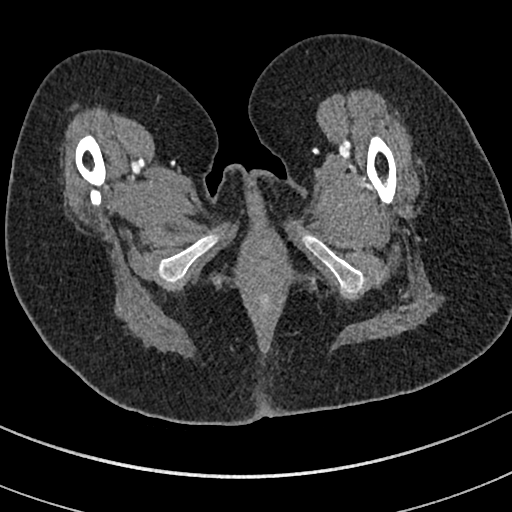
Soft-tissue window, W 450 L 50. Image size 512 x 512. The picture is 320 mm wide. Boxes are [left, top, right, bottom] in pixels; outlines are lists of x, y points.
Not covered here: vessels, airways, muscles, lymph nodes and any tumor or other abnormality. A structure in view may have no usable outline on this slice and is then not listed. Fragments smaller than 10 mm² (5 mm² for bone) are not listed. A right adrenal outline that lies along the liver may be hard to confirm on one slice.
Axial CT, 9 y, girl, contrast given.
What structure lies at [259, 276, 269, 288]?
Rectum.
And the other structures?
- Right proximal femur: [75, 135, 105, 186]; [90, 189, 100, 205]; 5.1 cm²
- Left proximal femur: [366, 136, 396, 203]; 5.9 cm²
- Other bones: outline 209,236 212,237 214,242 195,258 182,276 173,281 170,281 161,275 160,264 162,260 170,258 182,252 202,238; outline 306,236 315,238 337,257 346,262 354,269 358,270 361,273 363,279 361,286 355,289 344,289 331,269 322,260 320,260 317,257 316,252 306,244
- Skin surface: outline 329,33 364,36 401,52 421,67 464,115 510,206 510,325 478,357 454,373 417,391 380,401 269,417 235,427 171,423 112,403 46,345 22,308 8,272 1,226 12,157 26,112 38,87 56,65 78,52 108,49 135,56 177,81 209,116 217,135 215,177 233,165 275,171 280,165 260,140 250,120 252,89 264,69 285,49 306,38